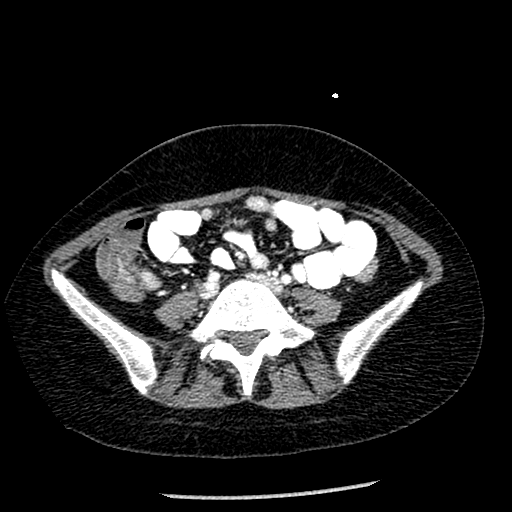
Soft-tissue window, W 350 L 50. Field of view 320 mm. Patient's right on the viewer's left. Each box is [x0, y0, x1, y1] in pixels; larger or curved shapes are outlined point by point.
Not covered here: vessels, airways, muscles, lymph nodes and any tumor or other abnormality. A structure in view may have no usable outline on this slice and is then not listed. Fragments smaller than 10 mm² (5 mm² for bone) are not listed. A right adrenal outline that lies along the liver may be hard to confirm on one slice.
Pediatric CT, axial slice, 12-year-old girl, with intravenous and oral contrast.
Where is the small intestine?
Outline 143,266 145,266 158,275 163,280 156,288 150,291 146,290 142,279 140,270; outline 204,207 218,207 219,210 213,218 204,220 193,235 182,235 180,237 180,243 196,258 197,263 168,263 160,260 148,245 149,225 156,218 157,214 167,210 194,210; [210, 246, 237, 270]; outline 230,228 240,231 249,229 253,234 257,249 271,260 269,265 264,269 254,269 248,261 246,252 237,244 222,237 222,234; outline 251,194 315,208 322,206 339,212 351,221 364,220 376,236 375,252 356,274 344,277 333,287 317,289 299,284 290,272 290,264 308,254 332,249 337,244 322,236 316,246 298,248 292,240 291,228 282,220 277,222 274,231 265,227 265,215 251,209 246,203 246,198.
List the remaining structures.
Large intestine: outline 136,216 145,218 141,248 135,261 145,298 141,301 121,301 96,272 96,247 109,231; outline 374,257 376,257 379,262 379,267 374,277 367,282 355,281 353,278 357,276 370,263
Skeleton: outline 53,270 61,275 94,307 142,340 150,348 155,377 151,383 145,386 144,393 132,382 126,364 111,342 70,305 54,284; outline 240,280 261,284 265,281 266,287 291,318 313,332 309,338 301,337 300,343 286,346 276,355 265,353 248,395 244,392 239,370 229,360 212,358 209,352 201,358 201,352 207,345 220,340 231,344 241,355 248,356 270,332 265,328 218,329 204,341 192,335 220,293; outline 419,282 421,285 413,300 398,314 395,321 384,329 364,351 354,373 345,382 345,375 340,373 337,359 340,347 347,333
Outer skin contour: outline 225,124 298,125 347,140 398,173 425,196 455,230 477,275 485,317 483,339 477,361 465,382 431,414 401,431 358,445 270,458 218,460 161,457 113,449 72,430 50,407 24,363 6,310 6,295 24,260 60,218 139,155 186,132